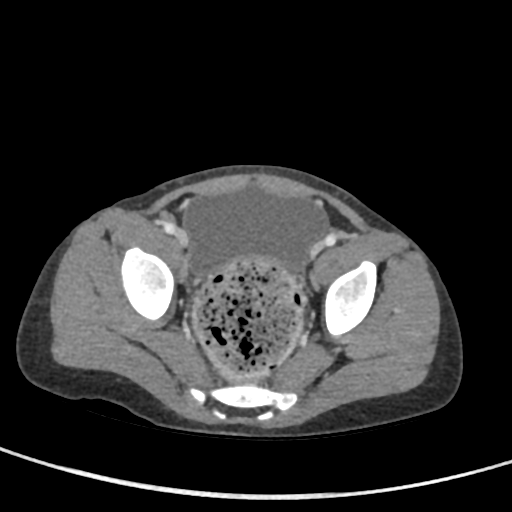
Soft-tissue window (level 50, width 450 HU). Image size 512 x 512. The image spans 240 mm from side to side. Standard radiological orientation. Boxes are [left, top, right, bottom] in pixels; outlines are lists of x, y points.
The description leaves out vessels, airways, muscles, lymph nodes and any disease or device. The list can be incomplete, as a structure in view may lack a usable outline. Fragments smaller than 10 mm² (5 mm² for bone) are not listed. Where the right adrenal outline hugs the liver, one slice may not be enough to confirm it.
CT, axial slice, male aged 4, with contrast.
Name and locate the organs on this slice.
- Urinary bladder: outline 251,181 276,192 313,200 325,212 327,230 309,248 304,270 297,272 274,259 247,255 211,273 195,275 188,262 189,242 183,223 187,203 196,196 232,190
- Rectum: outline 252,257 276,263 293,278 301,294 303,324 297,341 277,368 257,379 231,381 214,367 200,346 192,326 192,305 209,279 232,264
- Bones: outline 134,247 160,259 167,266 173,278 173,289 168,306 158,318 153,320 145,317 134,308 123,286 122,263 125,253; [191, 389, 204, 402]; outline 246,385 252,385 280,394 294,394 296,399 288,408 283,410 276,405 275,400 269,404 246,407 224,403 212,394 212,392 215,390; [214, 411, 223, 419]; [258, 412, 271, 419]; outline 363,261 371,262 376,270 375,288 371,305 361,321 355,326 346,332 334,335 327,328 325,319 325,301 328,290 340,276 357,268
- Skin surface: outline 243,164 292,168 331,182 395,224 427,254 449,293 461,335 461,377 455,393 444,406 414,421 347,435 295,440 227,439 166,431 109,403 51,396 28,380 17,358 17,332 34,284 63,238 82,220 114,202 179,176